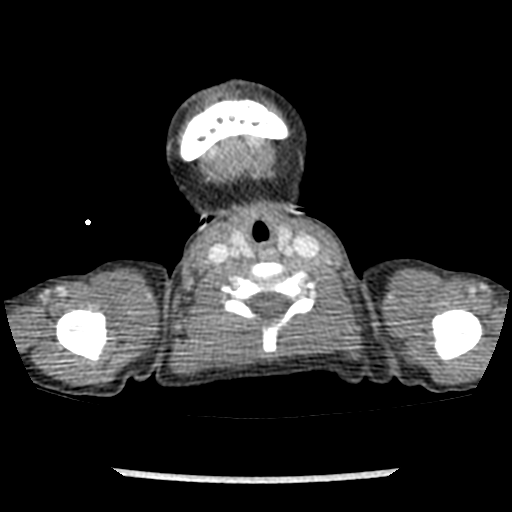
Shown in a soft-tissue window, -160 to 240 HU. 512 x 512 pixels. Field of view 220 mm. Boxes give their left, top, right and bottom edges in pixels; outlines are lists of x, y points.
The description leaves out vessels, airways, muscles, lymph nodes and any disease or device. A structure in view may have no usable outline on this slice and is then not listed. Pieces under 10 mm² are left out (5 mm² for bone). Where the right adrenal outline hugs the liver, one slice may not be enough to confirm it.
CT, axial slice, male, younger than 2 years, with intravenous contrast.
Anatomy:
Spinal canal at left=250, top=294, right=290, bottom=320. The esophagus is at left=258, top=248, right=279, bottom=260. Skeleton at left=56, top=310, right=107, bottom=360; outline (235, 100) (256, 102) (275, 114) (286, 127) (285, 137) (261, 138) (248, 134) (228, 136) (215, 142) (201, 155) (191, 160) (184, 159) (181, 154) (181, 141) (191, 120) (216, 103); outline (235, 277) (239, 277) (245, 280) (247, 279) (259, 287) (263, 288) (246, 298) (237, 299) (249, 309) (253, 315) (251, 317) (246, 317) (233, 311) (228, 311) (225, 308) (225, 303) (227, 301) (235, 300) (237, 298) (231, 293) (224, 291) (222, 288) (226, 286) (229, 287) (232, 291) (234, 291) (238, 287) (235, 285); left=252, top=262, right=282, bottom=278; outline (301, 297) (311, 298) (313, 300) (310, 309) (305, 312) (298, 312) (293, 314) (284, 323) (280, 325) (276, 330) (275, 349) (272, 351) (266, 351) (263, 347) (264, 330) (279, 324) (289, 308); outline (298, 272) (303, 272) (305, 274) (301, 282) (303, 285) (308, 282) (314, 283) (313, 293) (310, 292) (311, 291) (308, 287) (305, 287) (302, 284) (299, 286) (299, 293) (293, 297) (270, 288) (278, 282) (282, 282); left=432, top=309, right=481, bottom=359. The outer skin contour is at outline (234, 78) (274, 90) (299, 114) (306, 135) (301, 199) (307, 210) (336, 235) (354, 262) (368, 266) (393, 259) (415, 259) (483, 276) (505, 291) (508, 306) (497, 339) (482, 373) (473, 384) (458, 391) (435, 392) (400, 383) (355, 381) (326, 372) (304, 372) (192, 386) (143, 381) (106, 396) (64, 396) (44, 389) (34, 380) (10, 326) (7, 314) (10, 301) (38, 283) (84, 272) (107, 262) (138, 259) (166, 263) (175, 259) (194, 228) (195, 216) (168, 167) (168, 129) (178, 108) (194, 92) (214, 82).